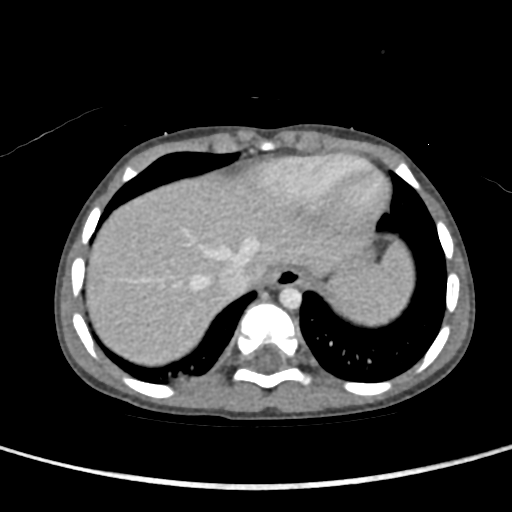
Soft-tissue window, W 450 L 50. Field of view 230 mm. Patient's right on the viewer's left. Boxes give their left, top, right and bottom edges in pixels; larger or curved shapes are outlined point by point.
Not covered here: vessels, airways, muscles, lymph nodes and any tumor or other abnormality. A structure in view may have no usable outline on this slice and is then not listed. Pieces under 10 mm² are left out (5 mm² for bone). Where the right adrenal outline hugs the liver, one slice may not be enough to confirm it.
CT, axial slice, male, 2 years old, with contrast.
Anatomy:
- Vertebral canal: left=254, top=346, right=281, bottom=373
- Right lung: outline (177, 152) (227, 154) (233, 155) (234, 158) (219, 167) (194, 175) (180, 177) (148, 189) (113, 208) (105, 216) (110, 201) (126, 183) (159, 158); outline (112, 355) (134, 366) (143, 368) (148, 371) (152, 371) (154, 373) (147, 379) (137, 377) (122, 367) (113, 358); outline (249, 294) (251, 295) (251, 298) (243, 308) (229, 340) (214, 362) (205, 371) (201, 372) (193, 364) (186, 369) (180, 367) (179, 363) (199, 347) (217, 316) (233, 302); area 9.4 cm²
- Left lung: outline (393, 175) (414, 190) (435, 226) (445, 263) (445, 304) (439, 328) (418, 359) (387, 379) (359, 381) (336, 375) (320, 363) (302, 333) (300, 309) (304, 295) (311, 292) (340, 322) (359, 331) (387, 328) (407, 311) (418, 286) (416, 258) (398, 231) (380, 226) (384, 216) (391, 212); area 22.9 cm²
- Heart: outline (320, 152) (354, 154) (375, 165) (383, 174) (388, 187) (385, 206) (376, 221) (363, 232) (341, 239) (324, 239) (305, 233) (266, 207) (238, 177) (240, 167) (255, 159); area 19.8 cm²
- Esophagus: left=271, top=268, right=302, bottom=288
- Liver: outline (213, 176) (235, 179) (274, 216) (311, 238) (333, 242) (368, 232) (372, 233) (372, 238) (322, 276) (303, 265) (275, 263) (258, 277) (248, 279) (246, 266) (260, 248) (258, 239) (250, 234) (237, 244) (232, 257) (222, 265) (217, 276) (220, 286) (233, 298) (213, 315) (196, 343) (160, 363) (145, 364) (130, 359) (103, 340) (90, 314) (88, 272) (96, 238) (111, 216) (133, 200) (171, 184); area 53.2 cm²
- Spleen: outline (396, 240) (406, 247) (414, 271) (413, 285) (406, 304) (395, 317) (380, 325) (365, 325) (347, 318) (330, 298) (326, 287) (329, 277) (335, 273) (352, 272) (377, 265); area 9.5 cm²
- Stomach: outline (367, 246) (371, 246) (375, 250) (375, 260) (372, 264) (351, 270) (333, 270) (333, 268) (340, 262); area 1.3 cm²
- Bone: left=71, top=258, right=84, bottom=295; left=73, top=314, right=95, bottom=356; left=82, top=208, right=99, bottom=243; left=123, top=168, right=136, bottom=180; outline (124, 378) (137, 380) (149, 384) (166, 386) (172, 391) (172, 394) (167, 397) (161, 398) (149, 396) (130, 387) (124, 381); outline (290, 368) (297, 369) (306, 378) (309, 379) (308, 382) (304, 383) (299, 380) (288, 379) (283, 380) (273, 386) (264, 387) (255, 382) (235, 379) (234, 377) (237, 371) (240, 369) (246, 369) (264, 375) (271, 375); left=238, top=303, right=297, bottom=355; left=345, top=383, right=390, bottom=395; left=396, top=163, right=418, bottom=187; outline (445, 327) (448, 328) (449, 332) (442, 348) (429, 364) (418, 371) (430, 347) (441, 330); left=438, top=222, right=453, bottom=257; left=446, top=274, right=459, bottom=311
- Body surface (skin): outline (298, 124) (351, 128) (389, 142) (415, 165) (441, 199) (463, 244) (474, 294) (471, 336) (456, 365) (428, 388) (387, 407) (350, 415) (275, 421) (236, 421) (149, 411) (107, 395) (87, 383) (66, 359) (58, 339) (54, 311) (56, 276) (64, 245) (76, 218) (112, 168) (140, 144) (181, 130) (207, 126) (273, 128)